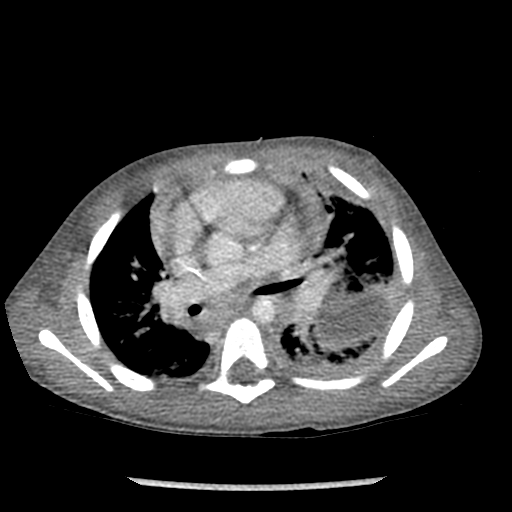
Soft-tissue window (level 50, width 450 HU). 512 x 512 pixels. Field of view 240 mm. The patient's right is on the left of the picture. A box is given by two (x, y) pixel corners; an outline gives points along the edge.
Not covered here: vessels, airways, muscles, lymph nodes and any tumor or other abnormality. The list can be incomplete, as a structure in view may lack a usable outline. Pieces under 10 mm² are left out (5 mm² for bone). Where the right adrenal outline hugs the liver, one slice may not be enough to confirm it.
Axial CT, 4-year-old boy, with intravenous contrast.
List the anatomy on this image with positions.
Right lung: outline (148, 197) (151, 200) (147, 214) (149, 239) (161, 265) (151, 281) (147, 300) (142, 303) (128, 301) (140, 308) (135, 324) (151, 314) (155, 322) (170, 326) (207, 346) (202, 363) (187, 374) (177, 371) (180, 365) (175, 360) (146, 372) (127, 365) (104, 338) (92, 305) (90, 285) (98, 257) (117, 226) with a hole (134, 253) (147, 268) (146, 272) (138, 274) (140, 279) (137, 282) (129, 277) (126, 261) with a hole (141, 324) (152, 327) (136, 340) (131, 333); area 19.8 cm²
Thymus: outline (173, 183) (179, 184) (180, 192) (177, 199) (169, 208) (166, 217) (166, 264) (161, 259) (154, 244) (151, 226) (151, 213) (159, 194) (169, 184); area 2.5 cm²
Heart: outline (244, 177) (278, 180) (299, 193) (307, 214) (307, 249) (297, 263) (269, 277) (237, 284) (211, 282) (193, 271) (176, 251) (173, 242) (176, 210) (188, 193) (211, 180); area 26.5 cm²
Esophagus: (205, 303)-(239, 329); area 1.4 cm²
Vertebral canal: (232, 358)-(256, 383)
Left lung: outline (331, 196) (339, 196) (365, 207) (377, 219) (387, 236) (393, 258) (393, 271) (387, 280) (368, 283) (359, 291) (347, 288) (343, 275) (344, 263) (339, 259) (340, 251) (324, 248) (332, 217) (325, 210) (324, 204); area 9.8 cm²
Bone: outline (43, 329) (49, 330) (72, 355) (95, 371) (111, 386) (112, 389) (108, 391) (79, 368) (70, 359) (58, 351) (45, 346) (40, 341) (38, 336); outline (79, 292) (84, 295) (91, 307) (99, 336) (98, 346) (94, 346) (91, 342) (86, 335) (79, 320) (77, 307) (77, 297); outline (115, 213) (119, 214) (118, 220) (96, 256) (90, 263) (87, 263) (90, 245) (95, 234); outline (112, 365) (120, 365) (143, 376) (151, 381) (153, 387) (149, 390) (141, 391) (135, 390) (123, 384) (112, 372); outline (242, 318) (251, 321) (258, 329) (267, 363) (263, 368) (259, 368) (248, 357) (241, 355) (227, 370) (225, 375) (227, 382) (231, 385) (255, 386) (261, 380) (269, 379) (274, 383) (269, 389) (246, 403) (228, 394) (205, 388) (201, 389) (203, 385) (214, 382) (221, 375) (223, 341) (226, 338) (230, 325) (237, 319); (225, 159)-(255, 173); (294, 377)-(361, 389); outline (331, 166) (340, 169) (354, 178) (368, 192) (369, 196) (364, 198) (352, 191) (333, 175) (329, 169); outline (441, 336) (444, 336) (447, 340) (444, 347) (440, 351) (418, 362) (388, 386) (384, 386) (382, 384) (384, 381) (412, 360) (430, 342); outline (409, 301) (411, 301) (413, 304) (413, 313) (411, 321) (398, 346) (389, 356) (385, 358) (383, 356) (383, 350) (388, 332) (396, 316) (405, 304); (393, 226)-(413, 283)
Body surface (skin): outline (286, 136) (324, 137) (357, 146) (376, 157) (408, 193) (467, 292) (479, 319) (479, 355) (461, 383) (426, 405) (352, 428) (216, 437) (155, 431) (113, 421) (62, 399) (33, 378) (14, 339) (6, 309) (7, 300) (59, 226) (95, 186) (124, 166) (170, 148)